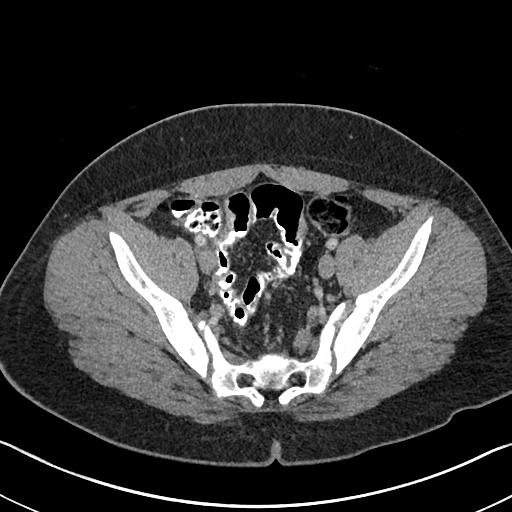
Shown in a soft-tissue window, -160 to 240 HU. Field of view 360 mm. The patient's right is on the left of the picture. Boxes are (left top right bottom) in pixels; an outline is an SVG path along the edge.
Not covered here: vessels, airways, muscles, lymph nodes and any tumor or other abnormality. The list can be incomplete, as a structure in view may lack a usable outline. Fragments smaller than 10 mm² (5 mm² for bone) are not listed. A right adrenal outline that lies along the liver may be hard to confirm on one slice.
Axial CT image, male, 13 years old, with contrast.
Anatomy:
- Large intestine: (169 197 223 243); (306 193 354 237)
- Small intestine: outline M261 182H274L302 195L308 232L292 274L266 285L253 319L242 328L228 318L222 299L216 292L212 275L218 264L212 246L220 238L225 225L219 198Z with a hole M265 218L275 221L282 241L265 243L271 270L252 272L238 295L237 290L231 287L236 275L228 268L231 248L256 221Z
- Bones: outline M428 219L431 220L430 232L417 269L387 299L358 350L338 372L334 341L331 342V371L321 391L300 393L286 403L280 401V396L287 390L302 388L306 384L307 375L302 369L292 371L283 383L273 387L257 385L250 373L241 372L235 377L239 388H253L263 398L260 405L242 394L217 393L212 384L215 371L213 356L207 347L204 376L186 362L167 338L150 303L123 275L110 240L112 232L126 243L143 272L182 305L204 344V332L198 326L201 322L210 330L229 364L251 366L265 356L298 362L312 360L320 347L322 331L334 310L340 304L344 305L333 323L335 339L354 310L358 296L383 283L395 271L417 231Z
- Skin surface: outline M248 103L313 104L366 115L422 146L473 189L511 247L510 395L463 411L432 431L349 459L312 465L272 463L260 467H222L163 459L102 441L37 406L1 375V280L74 177L107 149L154 122L205 106Z